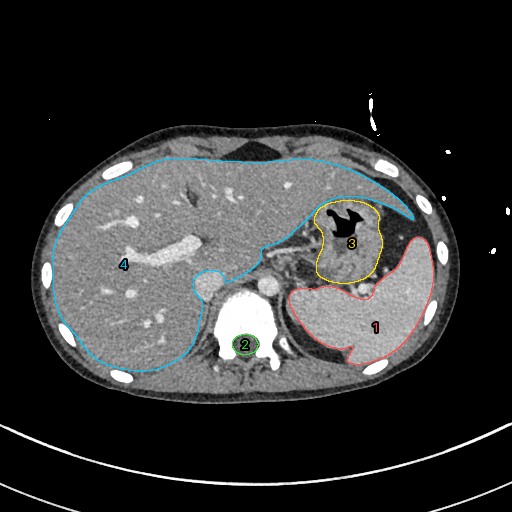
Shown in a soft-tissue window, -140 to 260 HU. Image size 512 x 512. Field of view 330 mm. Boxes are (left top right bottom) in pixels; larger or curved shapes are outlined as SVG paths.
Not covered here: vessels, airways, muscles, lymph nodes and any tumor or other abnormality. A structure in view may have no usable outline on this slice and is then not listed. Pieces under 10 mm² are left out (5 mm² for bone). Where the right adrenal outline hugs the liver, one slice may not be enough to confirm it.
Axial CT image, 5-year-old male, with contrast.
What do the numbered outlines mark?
1: spleen
2: spinal canal
3: stomach
4: liver
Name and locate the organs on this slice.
| Organ or tissue | Where |
|---|---|
| Spinal canal | (232 334 258 354) |
| Liver | outline M169 158L242 162L313 159L329 162L357 172L388 190L407 207L413 219L364 197L331 199L321 204L286 238L264 247L259 262L243 275L228 282L214 270L203 271L196 276L193 289L202 301V310L197 334L184 355L152 370L114 367L93 357L58 312L53 293L54 244L64 224L88 192L152 162Z |
| Spleen | outline M415 237L423 238L428 244L433 283L418 323L397 349L368 363H349L347 358L351 346L340 349L325 345L297 319L289 304L293 290L332 286L367 299L376 283L396 268L409 242Z |
| Stomach | outline M340 200L360 201L373 207L379 215L378 229L382 239L381 251L373 271L365 278L349 283L328 281L316 272V261L322 248L323 237L314 223V216L320 207Z |
| Right adrenal gland | (202 305 208 328) |
| Left adrenal gland | outline M286 302L297 324L292 320L288 314L286 310Z |
| Bones | (41 262 52 287); (55 204 72 225); (58 324 75 345); outline M121 162H130L131 167L127 171L109 179H106L102 176L105 170Z; (110 370 132 382); outline M245 291L256 294L270 306L277 330L271 343L279 361L276 369H272L271 359L268 356L259 358L255 354L259 347V340L250 333H241L233 338L231 346L235 355L231 359H224L219 354L220 345L214 334V328L220 310L228 298Z; (280 338 288 349); (363 359 387 374); (375 160 398 176); (416 195 431 213); (424 301 436 324); (437 242 447 263) |
| Skin surface | outline M186 124L228 128L294 124L337 126L371 138L414 172L442 205L455 236L459 256V281L453 309L431 350L411 367L368 387L311 399L255 403H185L141 397L94 383L70 367L50 343L32 296V259L42 226L59 198L109 156L147 134Z |